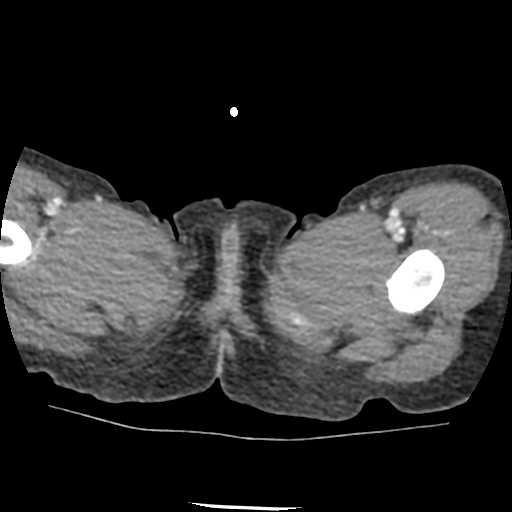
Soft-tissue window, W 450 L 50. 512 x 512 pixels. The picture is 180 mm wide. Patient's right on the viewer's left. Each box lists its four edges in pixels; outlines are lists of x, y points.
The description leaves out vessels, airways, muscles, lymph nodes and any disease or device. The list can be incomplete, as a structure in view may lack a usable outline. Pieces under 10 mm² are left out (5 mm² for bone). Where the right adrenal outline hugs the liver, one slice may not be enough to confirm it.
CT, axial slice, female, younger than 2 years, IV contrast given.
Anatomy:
The left proximal femur is at outline (419, 251) (427, 251) (440, 261) (443, 267) (442, 282) (433, 298) (420, 310) (414, 313) (401, 312) (392, 305) (388, 297) (387, 285) (404, 261). Other bones: left=0, top=220, right=31, bottom=264. Skin surface: outline (37, 154) (91, 172) (130, 198) (160, 211) (218, 199) (255, 200) (300, 213) (312, 213) (331, 207) (360, 184) (388, 172) (444, 163) (475, 166) (493, 177) (510, 202) (510, 208) (507, 208) (511, 239) (507, 298) (510, 308) (471, 390) (455, 405) (433, 413) (416, 414) (376, 405) (346, 419) (320, 421) (269, 413) (218, 393) (147, 403) (118, 403) (84, 395) (55, 383) (26, 361) (1, 310) (4, 304) (0, 272) (0, 223) (4, 208) (1, 200) (21, 162).